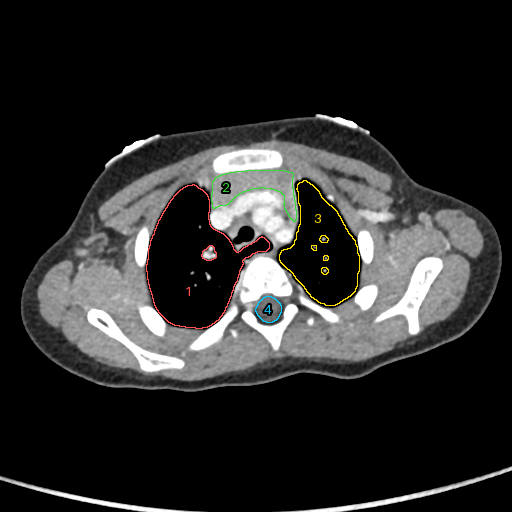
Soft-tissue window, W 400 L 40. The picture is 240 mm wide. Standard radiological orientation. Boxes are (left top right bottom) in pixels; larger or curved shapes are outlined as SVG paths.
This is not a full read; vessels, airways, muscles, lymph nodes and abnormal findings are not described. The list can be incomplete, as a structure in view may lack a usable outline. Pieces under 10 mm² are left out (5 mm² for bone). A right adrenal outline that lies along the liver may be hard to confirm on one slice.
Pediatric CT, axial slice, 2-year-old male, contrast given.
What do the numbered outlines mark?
1: right lung
2: thymus
3: left lung
4: spinal canal
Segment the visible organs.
Right lung: outline M192 184L208 196L210 225L223 233L237 252L261 236L269 242L266 251L253 253L242 261L224 312L214 323L202 328L174 325L158 312L146 271L148 248L158 220L173 196Z with a hole M210 245L216 256L207 260L201 255Z
Thymus: outline M246 170H285L293 173L292 187L296 209L295 221L289 217L284 208V196L279 191L270 188H253L240 193L226 205L212 207L211 194L214 178L221 174Z
Esophagus: outline M261 232L271 239L275 245L274 249L270 253H258L248 260L242 259L238 254V248L243 244L251 242Z
Spinal canal: outline M265 296H271L275 298L281 305V312L278 318L272 322L263 321L255 311L258 302Z
Left lung: outline M303 180L312 184L337 211L357 246V286L350 296L335 305H325L311 297L279 260L281 250L289 248L296 238L300 223L296 188Z
Bones: outline M91 309H99L104 311L112 319L120 331L131 342L140 348L152 353L179 359L183 362V365L180 368L168 367L152 371H146L142 369L138 359L130 349L88 321L87 313Z; (135 228 148 265); outline M144 306L152 308L162 319L164 323V332L162 335L155 334L144 323L139 309Z; outline M234 306L236 309L235 315L225 326L221 336L216 341L201 349H192L190 347L203 333L216 324Z; outline M250 148L275 150L280 155L281 162L275 167H269L265 169H246L240 172L225 171L220 173L214 169L213 162L218 156L234 150H237L241 153L242 151L248 150Z; outline M260 256L270 258L279 266L291 286V292L288 295L281 296L275 295L271 292H265L255 300L243 302L240 294L242 290L245 292L249 290L241 282L243 273L246 271L249 264Z; outline M289 304H293L297 308V311L283 330L279 341V345L276 349L261 332L250 325L242 317L244 312L249 311L255 317V320L259 324L263 326H273L284 319V310Z; outline M300 297H303L321 308L329 310L337 316V320L333 322L327 320L320 313L302 303Z; (355 285 377 309); (358 231 373 263); outline M428 257L440 259L442 267L430 284L418 308L417 317L419 329L415 333H411L409 331L408 320L402 313L376 321L383 312L397 304L404 296L416 266L420 261Z
Skin surface: outline M300 116H320L342 128L371 135L410 176L472 206L491 223L501 250L499 277L487 307L462 335L358 377L305 373L256 385L199 391L101 385L71 373L38 348L22 319L24 285L38 259L70 224L92 184L109 162L167 134Z